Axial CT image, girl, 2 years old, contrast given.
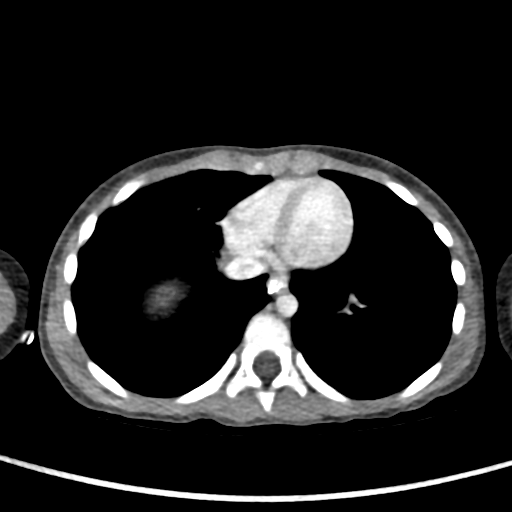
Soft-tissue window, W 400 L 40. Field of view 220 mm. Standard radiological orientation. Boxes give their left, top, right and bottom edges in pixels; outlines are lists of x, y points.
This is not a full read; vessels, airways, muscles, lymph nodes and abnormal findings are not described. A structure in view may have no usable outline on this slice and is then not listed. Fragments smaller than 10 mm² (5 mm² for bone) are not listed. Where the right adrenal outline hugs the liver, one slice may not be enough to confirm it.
Structures:
Right lung at outline (199, 170) (238, 172) (267, 179) (212, 222) (217, 228) (219, 244) (211, 247) (209, 253) (215, 273) (225, 280) (243, 282) (263, 276) (268, 301) (249, 317) (237, 344) (210, 377) (178, 395) (145, 395) (125, 387) (103, 369) (82, 342) (72, 300) (78, 257) (98, 221) (108, 211) (149, 186) with a hole (176, 265) (195, 270) (203, 280) (209, 279) (212, 287) (199, 296) (196, 306) (166, 332) (146, 332) (133, 313) (133, 293) (152, 274). The liver is at left=143, top=280, right=188, bottom=317. Heart at outline (290, 178) (324, 178) (342, 191) (349, 202) (352, 218) (351, 235) (345, 249) (323, 265) (292, 266) (283, 270) (273, 269) (261, 257) (234, 255) (226, 244) (220, 222) (254, 194). The spinal canal is at left=253, top=352, right=279, bottom=377. The esophagus is at left=266, top=276, right=287, bottom=294. Bones at left=64, top=254, right=76, bottom=282; left=64, top=300, right=75, bottom=333; left=79, top=214, right=96, bottom=242; outline (89, 362) (96, 365) (113, 379) (123, 389) (126, 395) (124, 397) (119, 395) (100, 383) (90, 371) (88, 367); left=114, top=182, right=140, bottom=203; outline (232, 354) (235, 355) (235, 361) (219, 387) (213, 393) (198, 400) (187, 403) (182, 403) (177, 400) (212, 378) (224, 366); outline (260, 316) (270, 317) (280, 323) (285, 329) (287, 333) (285, 345) (290, 350) (291, 365) (305, 388) (306, 391) (303, 395) (288, 384) (278, 387) (272, 385) (281, 372) (282, 366) (280, 357) (271, 349) (262, 349) (253, 358) (251, 367) (260, 381) (259, 386) (246, 385) (234, 396) (228, 395) (227, 388) (242, 364) (242, 352) (247, 343) (246, 333) (248, 328); left=258, top=392, right=273, bottom=410; outline (298, 354) (301, 355) (305, 363) (313, 373) (324, 383) (345, 398) (345, 401) (338, 401) (332, 399) (317, 390) (306, 379) (302, 370) (298, 366) (296, 362); left=387, top=182, right=417, bottom=204; outline (438, 363) (440, 364) (440, 368) (431, 381) (411, 395) (404, 397) (402, 395) (415, 380); left=434, top=222, right=452, bottom=245; left=452, top=260, right=465, bottom=284; left=453, top=304, right=464, bottom=333. The skin surface is at outline (294, 144) (344, 148) (395, 164) (423, 182) (449, 207) (487, 266) (495, 267) (510, 258) (510, 353) (498, 347) (492, 348) (462, 386) (404, 413) (335, 424) (258, 427) (230, 427) (205, 421) (162, 422) (105, 413) (74, 399) (35, 348) (23, 346) (1, 357) (1, 252) (12, 257) (30, 274) (39, 274) (68, 221) (87, 197) (108, 178) (145, 158) (205, 146) (259, 148).